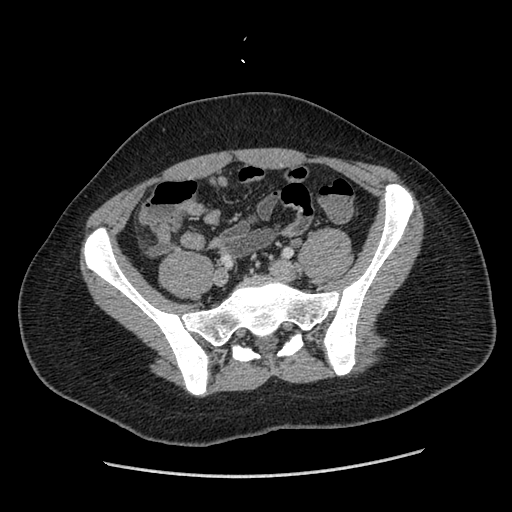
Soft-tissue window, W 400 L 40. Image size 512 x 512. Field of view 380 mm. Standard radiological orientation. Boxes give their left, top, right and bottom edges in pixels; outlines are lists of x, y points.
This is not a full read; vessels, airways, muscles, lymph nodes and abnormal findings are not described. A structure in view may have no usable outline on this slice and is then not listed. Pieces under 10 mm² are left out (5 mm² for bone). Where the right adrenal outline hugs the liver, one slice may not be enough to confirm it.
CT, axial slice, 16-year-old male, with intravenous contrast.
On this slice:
- Small intestine: left=211, top=174, right=225, bottom=187; outline (245, 165) (261, 165) (264, 167) (265, 172) (261, 177) (255, 181) (248, 184) (239, 185) (236, 181) (236, 173) (241, 166); outline (304, 164) (307, 164) (308, 166) (307, 177) (289, 177) (286, 174) (288, 170)
- Large intestine: outline (191, 179) (196, 181) (197, 199) (204, 206) (215, 210) (215, 218) (210, 221) (203, 216) (184, 217) (179, 226) (170, 231) (170, 241) (160, 246) (157, 235) (150, 228) (140, 223) (140, 208) (159, 182); outline (336, 176) (346, 178) (354, 190) (353, 213) (342, 225) (337, 224) (321, 206) (318, 206) (306, 231) (296, 236) (284, 237) (282, 232) (297, 217) (297, 213) (293, 209) (276, 201) (266, 221) (257, 211) (257, 205) (262, 199) (288, 181) (295, 178) (303, 180) (311, 190) (314, 190)
- Bones: outline (100, 228) (105, 230) (116, 263) (129, 283) (150, 305) (160, 311) (175, 314) (207, 357) (204, 392) (194, 394) (186, 387) (175, 354) (161, 328) (137, 304) (86, 263) (85, 243); outline (269, 283) (283, 284) (306, 294) (337, 292) (336, 305) (309, 329) (302, 329) (297, 323) (284, 320) (271, 332) (259, 335) (243, 326) (235, 329) (221, 345) (214, 345) (197, 331) (189, 330) (182, 319) (185, 314) (218, 307) (237, 289) (261, 287); outline (235, 346) (250, 349) (254, 353) (258, 354) (259, 357) (255, 357) (245, 361) (236, 359) (232, 355) (233, 348); outline (296, 335) (299, 335) (301, 337) (302, 345) (290, 355) (278, 355) (278, 352) (286, 343) (289, 342); outline (391, 184) (401, 186) (410, 195) (413, 206) (401, 237) (379, 267) (364, 294) (355, 328) (354, 363) (347, 373) (338, 374) (330, 362) (324, 339) (336, 315) (342, 292) (364, 274) (374, 257) (384, 230) (386, 187)
- Skin surface: outline (244, 92) (274, 92) (317, 104) (412, 157) (453, 196) (479, 241) (495, 314) (493, 347) (476, 371) (432, 399) (382, 421) (332, 429) (279, 429) (204, 447) (166, 445) (142, 439) (58, 395) (39, 379) (22, 344) (18, 300) (32, 259) (62, 213) (114, 152) (155, 116) (187, 102)